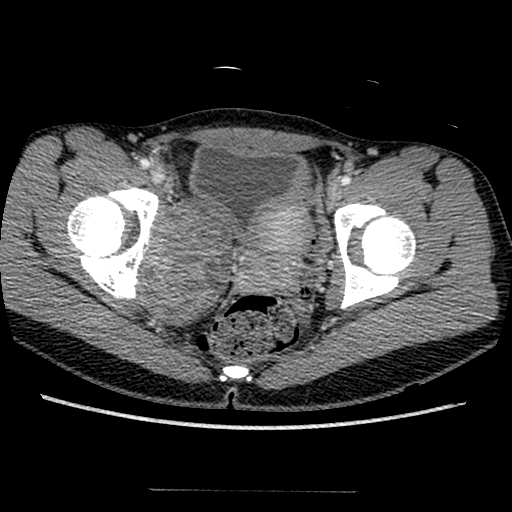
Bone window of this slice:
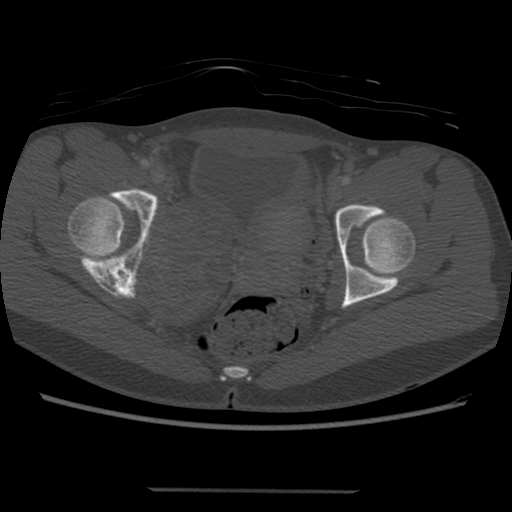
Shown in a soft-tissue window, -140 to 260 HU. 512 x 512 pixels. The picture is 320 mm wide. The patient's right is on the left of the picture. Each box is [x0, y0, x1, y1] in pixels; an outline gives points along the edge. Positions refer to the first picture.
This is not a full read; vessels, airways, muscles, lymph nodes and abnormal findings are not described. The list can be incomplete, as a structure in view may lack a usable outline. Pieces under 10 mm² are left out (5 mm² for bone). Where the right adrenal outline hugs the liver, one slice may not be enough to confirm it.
Pediatric CT, axial slice, girl, 16 years old, IV and oral contrast given.
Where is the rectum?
Outline 255,292 269,292 280,297 299,327 299,339 289,351 265,361 240,365 214,359 195,345 195,337 229,303 238,296.
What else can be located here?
Upper right femur: outline 95,197 105,198 115,203 123,220 118,247 102,255 88,254 78,248 73,243 69,232 69,221 73,210 82,201
Bladder: outline 202,145 225,145 241,153 298,155 302,159 298,190 289,200 262,209 255,217 251,233 240,237 228,212 196,195 191,188 194,156
Uterus with cervix: outline 284,205 299,206 308,218 305,242 295,259 295,283 280,291 247,289 239,283 237,272 242,258 256,249 257,220 262,213
Large bowel: outline 312,224 315,224 319,228 324,242 317,266 315,293 311,307 310,322 307,327 304,327 299,323 288,301 288,296 298,284 300,274 298,261 310,236; [297, 179, 315, 208]
Upper left femur: [363, 218, 413, 273]
Remaining bones: outline 130,188 138,188 154,194 157,197 157,209 137,267 135,295 133,297 117,297 96,282 82,266 80,258 84,253 102,256 114,251 121,254 137,241 140,235 140,219 137,212 129,210 121,204 118,206 107,197 113,191; [221, 366, 247, 379]; outline 348,204 378,206 386,215 370,223 366,222 361,226 351,228 346,245 349,261 354,266 363,268 368,266 381,274 393,273 397,278 397,284 386,293 343,307 342,300 346,274 340,256 334,217 339,208
Body surface (skin): outline 212,108 251,108 302,116 360,138 431,144 472,162 488,180 510,228 510,297 494,343 462,365 394,395 358,405 309,412 256,412 231,407 196,409 145,401 83,379 24,347 14,336 1,298 0,229 1,213 12,178 29,139 39,130 61,124 96,122 143,126